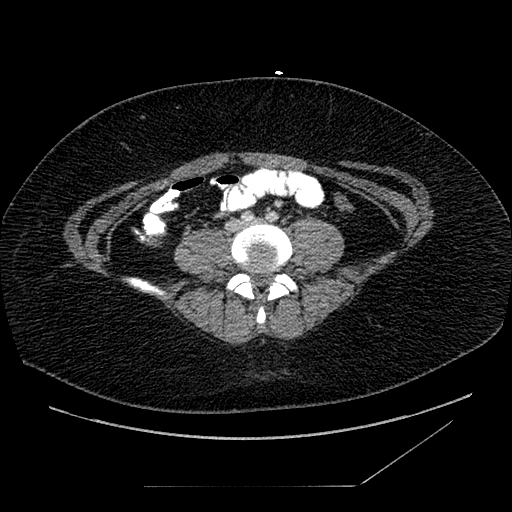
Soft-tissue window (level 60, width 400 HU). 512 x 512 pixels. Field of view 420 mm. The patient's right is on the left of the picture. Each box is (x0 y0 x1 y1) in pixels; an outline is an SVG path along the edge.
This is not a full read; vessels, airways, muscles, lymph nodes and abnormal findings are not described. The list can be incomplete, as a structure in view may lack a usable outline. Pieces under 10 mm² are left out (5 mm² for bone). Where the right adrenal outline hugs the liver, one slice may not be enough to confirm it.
CT, axial slice, 16 y, boy, with intravenous and oral contrast.
On this slice:
The large intestine is at outline M132 228L144 235L156 238L159 242L153 248L143 245L134 237L131 230Z; (333 192 352 214). Small intestine: outline M259 167L309 173L322 187L321 202L312 208L294 197L268 195L245 209L224 211L221 207L222 192L215 187L204 185L186 192L179 207L165 214L163 233H148L144 229L142 221L146 212L173 182L200 174H241Z. Bones at (132 279 150 289); (228 274 252 297); outline M257 224H267L275 226L287 236L291 244V254L287 259L281 262L279 261L276 248L266 241L260 239L246 246V255L242 261H238L234 258L232 255V244L237 235L250 226Z; (256 309 265 322); (268 274 295 299). The skin surface is at outline M253 76L319 80L375 98L431 130L480 172L510 221V291L496 333L461 359L380 395L325 407L243 415H171L124 407L69 387L27 365L14 338L2 295L0 239L2 218L33 169L72 129L112 104L169 86Z.